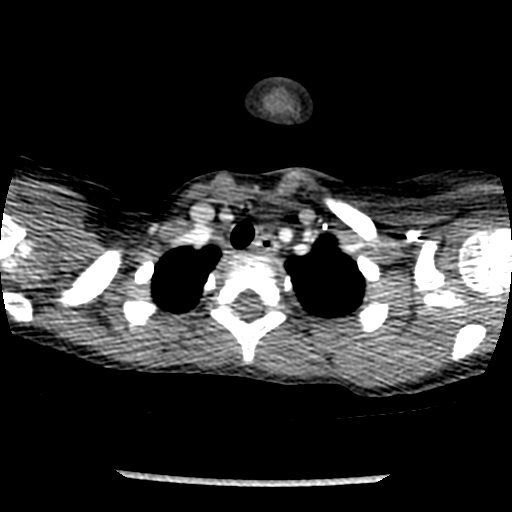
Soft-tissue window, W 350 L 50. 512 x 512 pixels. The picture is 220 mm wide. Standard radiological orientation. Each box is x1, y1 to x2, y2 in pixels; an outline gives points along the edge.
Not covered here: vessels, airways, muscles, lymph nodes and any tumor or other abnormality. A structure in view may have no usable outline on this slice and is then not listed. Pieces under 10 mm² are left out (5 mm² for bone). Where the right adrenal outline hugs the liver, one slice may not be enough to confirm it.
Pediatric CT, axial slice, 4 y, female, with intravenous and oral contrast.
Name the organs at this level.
Spinal canal, right lung, left lung and esophagus.
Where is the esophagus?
At x1=253 y1=232 x2=279 y2=254.
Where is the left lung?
Outline [327, 235, 333, 238, 339, 252, 354, 262, 363, 279, 363, 290, 358, 305, 346, 313, 332, 316, 317, 315, 302, 304, 286, 268, 289, 258, 306, 256, 312, 251, 316, 242].
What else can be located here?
- Spinal canal: outline [248, 296, 254, 296, 258, 298, 263, 304, 263, 312, 258, 317, 253, 319, 243, 319, 239, 317, 236, 312, 237, 301, 240, 298]
- Right lung: outline [183, 246, 194, 250, 214, 246, 219, 251, 219, 257, 207, 274, 196, 303, 185, 311, 171, 311, 159, 305, 154, 299, 152, 292, 154, 269, 166, 253]
- Bones: outline [5, 214, 10, 217, 9, 218, 12, 222, 19, 227, 24, 228, 25, 235, 23, 239, 20, 241, 28, 247, 28, 253, 26, 253, 25, 256, 21, 255, 22, 252, 18, 247, 20, 243, 18, 242, 15, 244, 13, 252, 9, 255, 9, 258, 1, 258, 0, 246, 1, 240, 3, 238, 3, 228, 6, 228, 8, 226, 3, 222]; outline [5, 293, 18, 294, 25, 299, 30, 304, 31, 317, 27, 320, 16, 319, 16, 317, 6, 307, 4, 297]; outline [106, 252, 114, 252, 118, 261, 115, 273, 107, 286, 95, 297, 84, 303, 71, 305, 63, 301, 62, 299, 66, 291, 71, 289, 78, 278]; outline [139, 298, 142, 298, 151, 304, 153, 306, 153, 310, 146, 317, 143, 324, 131, 326, 131, 323, 126, 317, 124, 311, 124, 305, 128, 301, 138, 301]; x1=135 y1=261 x2=153 y2=283; x1=205 y1=274 x2=215 y2=290; outline [220, 306, 228, 307, 234, 316, 237, 316, 240, 321, 247, 324, 262, 318, 271, 311, 276, 311, 283, 314, 284, 319, 277, 326, 267, 331, 258, 339, 258, 342, 254, 347, 253, 357, 251, 360, 247, 361, 244, 359, 242, 353, 242, 345, 234, 335, 224, 325, 219, 323, 211, 314, 212, 310, 217, 309]; outline [246, 259, 250, 259, 250, 261, 255, 264, 260, 263, 269, 266, 272, 274, 270, 277, 274, 280, 273, 283, 279, 291, 279, 299, 275, 304, 278, 307, 265, 303, 261, 296, 249, 287, 240, 291, 229, 303, 222, 304, 217, 299, 220, 290, 225, 285, 226, 281, 232, 278, 232, 273, 242, 268, 240, 266, 248, 266, 251, 268, 255, 267, 251, 263, 244, 260]; x1=285 y1=277 x2=289 y2=288; outline [329, 202, 345, 204, 367, 216, 371, 220, 375, 228, 375, 232, 371, 235, 360, 235, 351, 226, 336, 215, 330, 207, 328, 203]; x1=357 y1=256 x2=379 y2=280; outline [374, 302, 386, 304, 387, 313, 386, 317, 378, 328, 372, 331, 367, 331, 364, 328, 361, 313, 367, 306]; outline [426, 241, 435, 242, 436, 248, 433, 254, 433, 264, 444, 277, 444, 283, 437, 289, 442, 291, 449, 291, 455, 294, 456, 295, 454, 297, 462, 301, 459, 305, 446, 307, 442, 305, 429, 305, 424, 301, 423, 298, 427, 294, 435, 293, 439, 295, 441, 293, 440, 291, 435, 291, 433, 289, 420, 289, 415, 283, 415, 266, 418, 261, 422, 246]; outline [471, 324, 481, 326, 485, 330, 484, 336, 473, 348, 472, 351, 462, 357, 455, 359, 453, 356, 454, 345, 456, 342, 455, 338, 457, 337, 459, 331, 462, 328]; outline [503, 228, 508, 230, 511, 246, 509, 283, 508, 287, 502, 287, 503, 291, 501, 293, 487, 295, 487, 291, 474, 289, 464, 281, 458, 265, 460, 250, 465, 247, 464, 243, 477, 232, 487, 232, 486, 234, 490, 236, 492, 232]
- Skin surface: outline [28, 162, 78, 170, 137, 204, 158, 200, 185, 182, 215, 171, 260, 172, 304, 167, 364, 183, 388, 182, 448, 169, 484, 172, 495, 179, 510, 206, 507, 211, 511, 229, 510, 306, 491, 354, 477, 373, 442, 387, 404, 396, 367, 397, 329, 385, 286, 385, 230, 376, 144, 373, 96, 365, 22, 337, 1, 307, 1, 205, 16, 171]; outline [275, 77, 286, 78, 299, 84, 309, 96, 311, 109, 309, 115, 301, 122, 291, 125, 275, 124, 260, 119, 249, 109, 247, 97, 251, 89, 259, 82]